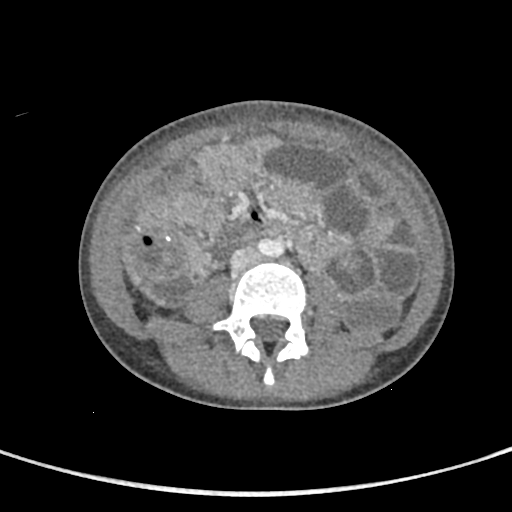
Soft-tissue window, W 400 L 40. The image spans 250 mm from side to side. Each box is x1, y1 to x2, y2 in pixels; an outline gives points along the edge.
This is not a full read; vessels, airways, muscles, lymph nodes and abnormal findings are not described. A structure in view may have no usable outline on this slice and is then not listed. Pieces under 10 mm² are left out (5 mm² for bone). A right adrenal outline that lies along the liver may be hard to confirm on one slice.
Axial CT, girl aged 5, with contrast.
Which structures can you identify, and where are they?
- Large intestine: outline [149, 229, 173, 233, 185, 250, 193, 277, 194, 295, 181, 306, 169, 308, 155, 303, 143, 295, 128, 276, 120, 252, 120, 240, 123, 235, 130, 232]; x1=341 y1=287 x2=401 y2=333; about 15.9 cm² on this slice
- Small intestine: outline [247, 133, 280, 134, 331, 146, 358, 159, 383, 178, 402, 200, 415, 231, 421, 267, 414, 290, 404, 299, 381, 285, 370, 285, 353, 293, 344, 291, 324, 272, 305, 267, 294, 240, 286, 234, 256, 239, 222, 259, 206, 251, 204, 264, 195, 275, 184, 243, 174, 231, 160, 227, 134, 227, 136, 207, 165, 170, 210, 142] with a hole [258, 175, 268, 176, 276, 185, 276, 189, 265, 198, 269, 206, 282, 211, 318, 209, 324, 223, 348, 236, 352, 244, 341, 244, 311, 224, 298, 228, 268, 220, 254, 206, 247, 221, 227, 221, 225, 207, 219, 197, 230, 189, 242, 190] with a hole [186, 225, 211, 231, 215, 235, 214, 245, 202, 248, 197, 239, 185, 233]; about 63.2 cm² on this slice
- Skeleton: outline [271, 264, 289, 268, 298, 276, 303, 286, 304, 306, 299, 316, 307, 352, 297, 359, 277, 359, 278, 354, 289, 343, 285, 333, 290, 321, 284, 316, 265, 313, 253, 315, 249, 319, 255, 336, 246, 340, 253, 342, 258, 350, 257, 361, 236, 349, 226, 329, 214, 328, 217, 322, 232, 314, 234, 296, 243, 275, 254, 267]; x1=264 y1=368 x2=273 y2=384
- Outer skin contour: outline [259, 99, 299, 102, 335, 110, 387, 136, 423, 173, 437, 196, 449, 227, 454, 280, 447, 313, 437, 335, 421, 358, 402, 376, 348, 403, 319, 409, 256, 410, 215, 407, 178, 397, 134, 375, 114, 358, 92, 327, 82, 300, 78, 274, 82, 229, 100, 185, 117, 161, 140, 139, 178, 118, 222, 104]